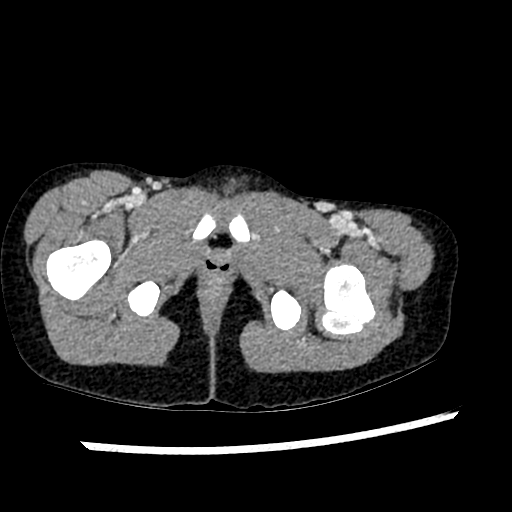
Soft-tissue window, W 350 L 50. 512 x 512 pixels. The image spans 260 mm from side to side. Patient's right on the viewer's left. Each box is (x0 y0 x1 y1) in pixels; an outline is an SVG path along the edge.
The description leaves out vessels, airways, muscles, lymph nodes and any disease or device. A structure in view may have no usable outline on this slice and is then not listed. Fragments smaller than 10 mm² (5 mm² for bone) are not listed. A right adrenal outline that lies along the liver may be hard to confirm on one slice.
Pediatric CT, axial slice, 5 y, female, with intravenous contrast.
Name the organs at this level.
Right proximal femur and left proximal femur.
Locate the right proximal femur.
Outline M90 240H100L107 245L111 256L110 264L105 272L80 297L69 299L59 293L51 281L48 269L49 258L59 248L79 245Z; 6.9 cm².
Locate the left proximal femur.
Outline M336 265H350L361 273L364 279L365 291L375 312L366 326L355 333H336L327 329L323 323V316L326 311L324 278L327 270Z; 7.4 cm².
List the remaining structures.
- Other bones: outline M147 281H152L158 287L159 295L153 310L147 315H139L130 307L128 295L140 284Z; (193 214 215 239); outline M238 215L243 218L247 226L250 235V238L247 241L237 240L232 235L229 229L231 221Z; outline M280 290H283L291 296L297 302L301 310L299 319L293 326L288 329H282L278 327L274 323L271 315V300L273 296Z
- Skin surface: outline M79 162L122 164L167 176L185 175L218 165L242 166L267 174L288 188L309 196L395 204L430 212L448 225L458 250L445 339L436 354L415 369L341 399L296 408L237 409L210 404L157 409L106 401L52 385L37 375L22 357L1 300V230L33 181L49 170Z